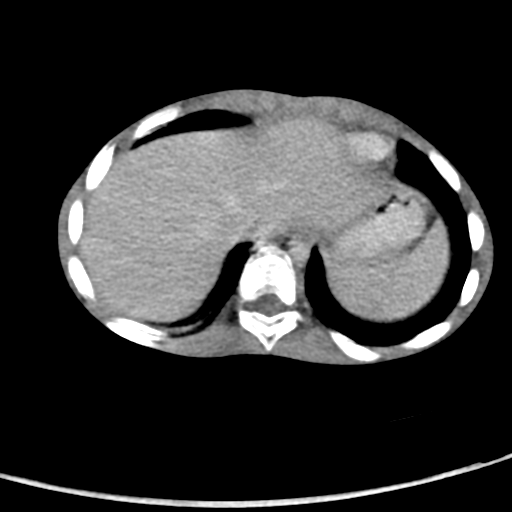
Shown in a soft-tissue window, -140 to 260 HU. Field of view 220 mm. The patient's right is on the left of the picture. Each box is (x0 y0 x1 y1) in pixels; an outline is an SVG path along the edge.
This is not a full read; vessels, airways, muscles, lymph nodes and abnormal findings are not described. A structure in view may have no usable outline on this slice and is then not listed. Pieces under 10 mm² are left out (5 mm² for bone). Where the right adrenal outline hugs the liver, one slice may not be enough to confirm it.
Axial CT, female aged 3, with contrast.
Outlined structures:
Liver: outline M304 119L318 120L336 128L338 131L332 139V147L342 168L362 181L385 186L387 190L334 231H323L300 219L285 223H253L227 249L217 275L201 301L178 319L156 321L132 317L113 310L104 302L82 259L80 242L88 204L121 157L174 136L214 131L248 133L273 124Z
Right lung: (184 112 239 125); (219 250 244 288)
Spinal canal: (257 294 280 314)
Esophagus: (291 222 309 235)
Left lung: outline M400 143L408 144L422 154L455 194L467 227L469 266L455 303L442 319L397 341L360 342L322 319L312 304L306 291V274L314 252L321 260L327 290L337 304L356 320L382 327L404 325L424 314L443 292L456 254L453 228L445 215L418 183L400 172Z
Spleen: outline M437 220L441 221L445 231L446 264L436 288L418 308L401 317L382 320L359 315L339 300L330 279L333 260L378 258L409 251Z
Stomach: outline M393 190L405 192L419 202L424 216L419 236L407 246L385 255L357 258L336 256L330 248L334 234Z
Heart: outline M362 130L379 132L393 140V165L388 175L381 181H368L357 177L342 165L337 156L334 139L347 132Z
Skeleton: (68 200 83 243); outline M72 257H75L79 260L87 274L93 290V298L82 294L78 290L70 276L68 270V262Z; outline M106 146L109 148L112 146L113 147L111 163L107 172L98 185L93 189H88L86 187V177L88 170L94 159Z; outline M117 318L130 319L155 330H158L162 333L160 339L152 341L155 345H148L138 342L136 340H132L126 336H122L118 332L112 330L107 325L108 322H112Z; (134 109 177 137); outline M240 311L250 313L256 312L267 317H271L284 312L294 311L299 315V318L295 321V326L292 329L279 337L274 342L271 348L267 349L257 336L242 326L239 316Z; (240 246 295 304); outline M332 333L340 334L353 343L376 353L378 356L374 359L369 360H359L353 358L346 354L334 341L331 335Z; (404 322 449 347); (430 152 460 189); (461 270 478 305); (468 213 483 250)
Outer skin contour: outline M242 88L342 96L372 105L402 121L460 175L487 221L492 241V263L478 301L449 334L414 353L366 364L328 365L257 355L194 358L157 351L125 339L102 325L84 308L64 277L57 247L60 207L72 181L104 143L145 114L182 100Z